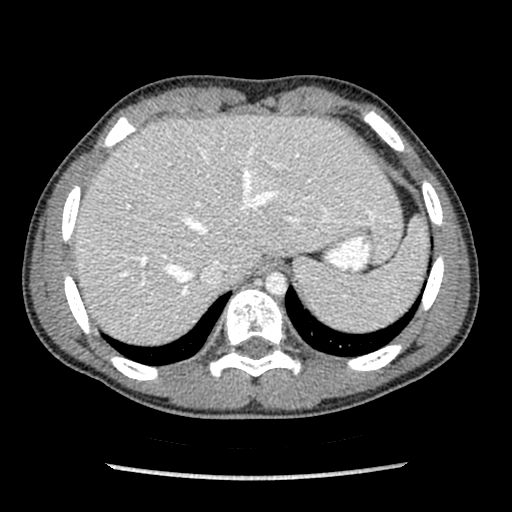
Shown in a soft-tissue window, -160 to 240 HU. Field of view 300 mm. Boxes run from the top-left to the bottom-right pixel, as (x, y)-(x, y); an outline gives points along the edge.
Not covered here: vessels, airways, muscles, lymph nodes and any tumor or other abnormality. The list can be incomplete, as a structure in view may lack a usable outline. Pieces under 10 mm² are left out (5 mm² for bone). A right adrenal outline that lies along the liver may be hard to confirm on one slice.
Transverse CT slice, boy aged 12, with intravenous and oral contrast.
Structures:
- Liver: outline (220, 115) (317, 117) (343, 125) (373, 158) (397, 197) (402, 218) (397, 247) (386, 261) (373, 264) (372, 233) (365, 225) (318, 249) (292, 255) (264, 256) (252, 268) (241, 273) (231, 273) (209, 262) (201, 268) (198, 278) (207, 284) (225, 283) (227, 287) (215, 295) (185, 332) (157, 344) (138, 344) (120, 339) (93, 319) (80, 284) (75, 235) (85, 197) (114, 152) (144, 126) (161, 120)
- Right lung: outline (223, 296) (226, 298) (225, 302) (201, 346) (187, 357) (167, 363) (144, 363) (124, 354) (113, 344) (113, 342) (116, 342) (135, 348) (161, 348) (168, 346) (191, 332) (215, 302)
- Vertebral canal: (242, 336)-(268, 359)
- Esophagus: (261, 256)-(283, 272)
- Left lung: outline (290, 289) (294, 292) (301, 307) (311, 317) (330, 330) (340, 334) (363, 336) (378, 333) (396, 324) (406, 316) (408, 318) (395, 335) (370, 351) (352, 355) (330, 353) (311, 345) (294, 325) (286, 308) (286, 294)
- Spleen: outline (415, 213) (424, 214) (427, 221) (429, 256) (421, 287) (411, 306) (398, 319) (372, 331) (350, 333) (326, 325) (310, 312) (292, 283) (294, 257) (303, 255) (349, 275) (370, 272) (396, 255)
- Stomach: (320, 227)-(371, 273)
- Bone: (62, 186)-(80, 240); outline (67, 276) (69, 276) (75, 284) (80, 299) (84, 306) (84, 309) (86, 311) (89, 330) (88, 332) (86, 332) (80, 326) (70, 309) (64, 289) (64, 282); outline (122, 117) (126, 119) (127, 122) (134, 128) (134, 130) (114, 144) (110, 146) (106, 145) (106, 137) (118, 120); outline (114, 357) (124, 358) (154, 368) (157, 374) (153, 379) (148, 380) (138, 380) (135, 378) (131, 378) (121, 372) (113, 364) (112, 358); outline (277, 350) (279, 350) (296, 363) (299, 363) (299, 370) (296, 373) (294, 372) (293, 368) (276, 367) (270, 368) (259, 375) (254, 376) (236, 367) (224, 367) (220, 370) (219, 375) (216, 376) (212, 373) (210, 369) (210, 365) (213, 362) (216, 362) (232, 352) (243, 357) (258, 360) (265, 356) (271, 355); (226, 289)-(282, 344); outline (394, 345) (400, 346) (399, 351) (390, 361) (377, 369) (356, 370) (353, 369) (348, 363) (353, 359) (370, 354) (387, 346); outline (370, 112) (373, 112) (379, 116) (393, 129) (401, 140) (403, 145) (402, 150) (398, 150) (392, 147) (364, 119) (365, 116); outline (425, 182) (433, 188) (439, 200) (442, 210) (442, 222) (440, 224) (437, 224) (432, 221) (427, 210) (422, 191) (422, 186); outline (438, 258) (441, 258) (443, 262) (442, 280) (435, 299) (431, 305) (425, 309) (422, 301) (424, 291) (432, 267)
- Body surface (skin): outline (187, 74) (238, 78) (311, 74) (337, 78) (371, 91) (409, 126) (453, 186) (467, 216) (477, 255) (479, 297) (475, 317) (462, 344) (445, 362) (395, 391) (334, 413) (292, 419) (202, 419) (174, 415) (137, 403) (67, 366) (42, 343) (28, 319) (22, 293) (26, 237) (42, 191) (68, 153) (116, 102) (156, 80)